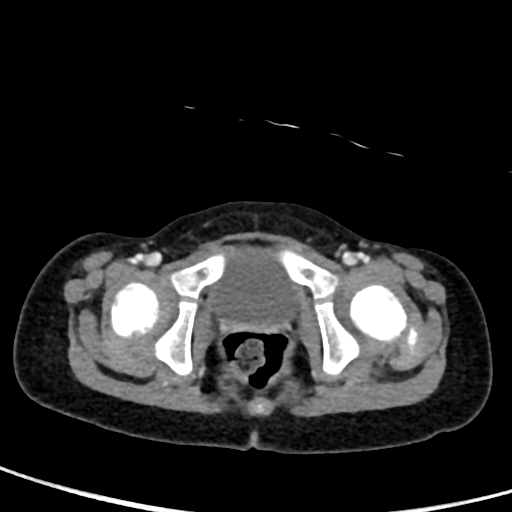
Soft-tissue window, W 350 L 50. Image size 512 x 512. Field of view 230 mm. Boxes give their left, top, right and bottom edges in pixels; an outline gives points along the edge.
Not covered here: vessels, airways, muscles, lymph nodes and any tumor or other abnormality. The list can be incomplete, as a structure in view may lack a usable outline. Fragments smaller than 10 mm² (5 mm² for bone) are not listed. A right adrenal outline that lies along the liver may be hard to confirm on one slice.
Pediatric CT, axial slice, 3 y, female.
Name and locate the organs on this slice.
- Urinary bladder: outline (235, 253) (264, 254) (281, 263) (297, 297) (298, 312) (295, 318) (261, 325) (224, 323) (217, 319) (211, 304) (210, 291) (213, 284) (226, 273) (227, 257); about 10.4 cm² on this slice
- Rectum: outline (233, 330) (278, 330) (292, 339) (288, 370) (269, 390) (253, 391) (226, 374) (220, 359) (218, 340) (224, 333); about 7.6 cm² on this slice
- Right femoral head: left=111, top=282, right=158, bottom=337; about 4.4 cm² on this slice
- Left proximal femur: outline (376, 284) (387, 287) (395, 295) (407, 317) (407, 322) (402, 332) (395, 339) (388, 342) (378, 341) (361, 333) (351, 322) (348, 315) (349, 305) (355, 293); left=406, top=327, right=416, bottom=351; about 5.5 cm² on this slice
- Other bones: outline (183, 302) (192, 303) (195, 310) (189, 342) (191, 368) (187, 373) (181, 374) (157, 356) (156, 344) (177, 320) (180, 312) (180, 305); outline (214, 256) (219, 256) (223, 261) (222, 270) (219, 277) (211, 283) (202, 287) (194, 297) (184, 295) (179, 292) (173, 281) (174, 276) (183, 270); outline (288, 252) (295, 254) (326, 271) (337, 282) (334, 288) (328, 294) (322, 297) (317, 297) (314, 295) (309, 286) (295, 281) (290, 276) (283, 260) (284, 255); outline (323, 303) (329, 303) (331, 305) (335, 318) (357, 345) (357, 354) (337, 373) (329, 373) (324, 369) (324, 346) (317, 312) (317, 306)
- Outer skin contour: outline (249, 200) (306, 206) (369, 238) (429, 250) (452, 262) (468, 279) (479, 299) (490, 339) (491, 386) (475, 417) (458, 429) (410, 445) (353, 453) (294, 455) (173, 445) (131, 437) (52, 411) (25, 393) (14, 370) (16, 325) (34, 279) (58, 250) (87, 234) (144, 235) (186, 214) (225, 202)